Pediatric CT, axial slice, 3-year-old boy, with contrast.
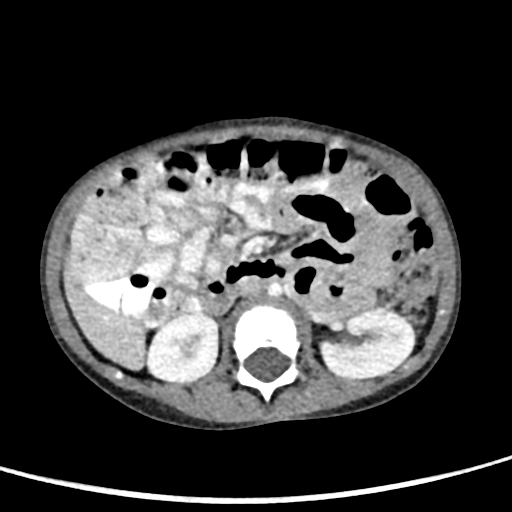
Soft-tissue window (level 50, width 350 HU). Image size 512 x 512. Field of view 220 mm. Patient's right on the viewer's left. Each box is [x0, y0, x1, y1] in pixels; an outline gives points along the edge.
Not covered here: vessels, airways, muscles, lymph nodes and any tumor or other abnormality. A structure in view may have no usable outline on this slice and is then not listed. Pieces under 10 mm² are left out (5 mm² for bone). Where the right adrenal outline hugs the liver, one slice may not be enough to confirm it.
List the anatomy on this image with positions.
The spinal canal is at outline 260,350 271,350 277,353 283,360 283,366 281,371 277,376 272,379 262,379 257,377 252,373 250,369 250,362 253,355. The liver is at outline 64,271 91,301 118,316 137,322 143,328 145,360 139,370 132,371 106,358 88,341 72,313 66,293. Duodenum: outline 254,256 266,256 286,264 288,271 285,279 280,282 249,279 240,286 233,304 224,313 220,315 208,313 202,307 199,299 199,289 202,282 210,276 219,274 229,262. Small intestine: outline 179,148 201,150 210,170 232,182 297,186 346,175 373,179 383,170 389,172 407,189 416,208 387,246 393,281 375,293 377,302 374,306 362,309 347,319 299,305 286,282 290,266 276,254 307,236 314,229 310,225 292,234 259,231 249,236 237,246 233,257 219,272 201,280 195,294 135,268 135,257 146,245 145,227 152,222 147,200 158,180 156,160 160,155. Large intestine: outline 140,161 151,164 157,176 145,202 149,223 143,226 144,244 136,251 131,269 143,271 157,282 171,284 199,302 197,311 180,313 149,329 138,319 113,311 90,297 79,287 68,268 70,234 89,196 114,172; outline 244,136 293,138 339,146 362,156 379,171 373,177 343,173 293,184 271,180 231,180 217,174 206,160 204,145 215,140; outline 416,214 424,215 431,226 438,266 437,283 429,303 429,316 421,323 413,321 399,302 388,307 379,301 382,292 395,280 389,246 399,231. Right kidney: outline 191,313 208,316 217,326 217,352 213,366 203,376 188,382 169,381 154,375 147,365 148,351 154,336 169,321. The left kidney is at outline 373,308 391,310 408,321 414,335 410,353 397,366 378,376 351,378 333,372 324,361 321,344 323,342 350,348 364,341 367,337 361,333 350,333 347,323 354,316. Skeleton: outline 257,306 268,306 282,310 291,318 295,327 295,339 299,343 293,358 283,353 277,347 268,345 257,347 240,361 234,347 236,325 245,312; outline 292,364 294,365 297,371 296,376 291,382 277,386 271,392 268,399 266,399 256,387 241,383 237,377 237,374 241,366 257,380 264,383 269,383 277,379. Outer skin contour: outline 267,115 299,118 368,136 401,152 425,172 447,207 459,247 461,291 453,331 440,357 419,382 397,397 358,413 227,431 190,429 156,421 130,409 99,388 72,363 56,341 44,311 39,277 41,248 48,222 58,201 76,179 96,163 135,142 203,122.